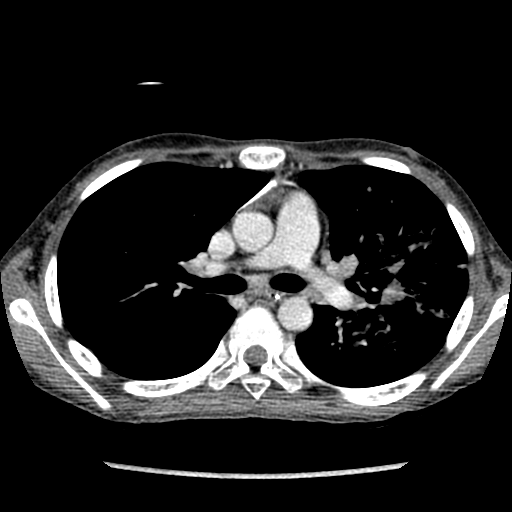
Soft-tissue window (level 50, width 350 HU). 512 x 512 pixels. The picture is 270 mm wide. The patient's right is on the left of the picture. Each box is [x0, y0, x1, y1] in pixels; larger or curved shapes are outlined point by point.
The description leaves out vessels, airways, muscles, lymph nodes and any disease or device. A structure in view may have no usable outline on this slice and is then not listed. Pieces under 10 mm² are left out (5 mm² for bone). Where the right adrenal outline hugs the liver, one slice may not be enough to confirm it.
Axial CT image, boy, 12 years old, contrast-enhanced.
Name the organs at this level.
Right lung, thymus, spinal canal, esophagus and left lung.
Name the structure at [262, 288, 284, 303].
Esophagus.
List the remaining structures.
- Right lung: outline 161,162 196,168 251,170 264,174 267,181 211,234 204,249 173,264 198,278 225,277 229,293 202,292 220,296 235,311 217,346 192,371 163,379 136,379 111,369 92,347 81,343 68,328 58,292 58,251 70,221 87,198 123,174 with a hole 150,281 160,284 120,304 110,303 with a hole 175,281 185,281 194,288 173,298 171,293
- Thymus: outline 276,176 283,176 286,179 296,183 299,187 297,188 287,184 275,185 240,211 236,211 239,207 258,193 271,178
- Spinal canal: [245, 346, 266, 365]
- Left lung: outline 342,166 381,168 406,174 420,182 445,209 465,251 465,260 454,267 465,271 467,288 441,346 414,371 386,383 365,387 331,383 309,369 302,360 296,339 312,326 316,306 330,306 338,312 333,325 339,350 344,343 344,326 352,322 345,315 349,312 357,315 365,308 393,307 410,298 419,316 427,313 442,320 451,316 443,307 426,307 424,303 427,300 420,297 422,294 399,278 407,258 417,250 432,246 432,237 414,240 403,250 389,250 383,255 382,264 377,269 391,275 383,287 372,285 368,288 359,279 353,280 354,289 347,287 347,281 356,275 360,260 353,251 338,259 332,256 330,217 300,181 301,174 307,170 333,170 with a hole 379,231 386,239 380,254 375,235 with a hole 380,312 392,330 375,336 373,332 381,326 375,314 with a hole 367,321 372,323 366,335 368,346 352,348 351,332 362,329; [367, 291, 378, 301]
- Bones: outline 20,298 25,299 29,302 49,341 62,359 97,394 108,403 108,407 103,408 100,406 91,394 65,369 43,337 34,328 27,324 18,322 14,319 10,313 9,307 14,300; [45, 257, 61, 325]; outline 71,340 83,346 96,358 100,365 99,375 92,375 77,362 69,348 68,343; outline 132,160 140,161 131,169 108,181 84,198 81,197 83,191 103,173 122,163; outline 258,307 269,314 281,333 284,345 278,357 298,375 300,387 297,389 290,391 261,372 262,365 267,361 267,352 258,343 250,345 243,353 242,358 248,371 218,389 210,385 209,374 192,387 162,396 136,395 124,388 128,382 168,380 189,374 204,365 223,342 225,354 221,356 225,359 210,372 218,371 232,356 229,343 234,336 232,330 237,320 252,308; [240, 146, 283, 168]; [243, 377, 269, 397]; outline 290,344 293,345 295,352 302,364 315,377 320,380 319,381 312,379 309,380 298,369 289,364 285,360 284,354; outline 416,374 422,374 424,376 419,385 403,397 386,404 357,404 349,401 340,390 340,388 359,389 381,386; outline 372,157 388,158 400,162 408,168 409,172 396,171 385,167 373,165 365,161 367,158; outline 506,294 507,299 503,305 504,313 497,318 478,338 457,367 436,388 433,388 432,386 439,376 460,356 467,344 484,326 488,320 496,301; outline 470,297 473,303 470,321 460,340 454,347 450,349 447,346 448,334 464,302; outline 449,204 459,212 470,229 474,243 473,251 471,253 469,253 464,246 452,221 448,211
- Skin surface: outline 169,132 232,139 369,138 410,148 443,168 465,191 511,258 510,303 491,355 478,378 461,391 429,407 383,421 349,424 268,419 129,424 97,417 42,390 24,364 1,301 1,254 86,164 131,140